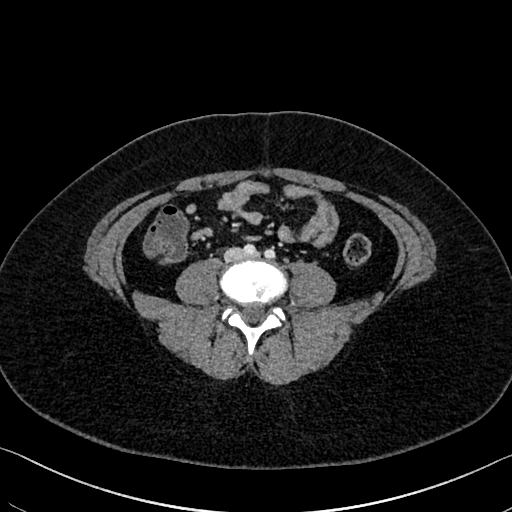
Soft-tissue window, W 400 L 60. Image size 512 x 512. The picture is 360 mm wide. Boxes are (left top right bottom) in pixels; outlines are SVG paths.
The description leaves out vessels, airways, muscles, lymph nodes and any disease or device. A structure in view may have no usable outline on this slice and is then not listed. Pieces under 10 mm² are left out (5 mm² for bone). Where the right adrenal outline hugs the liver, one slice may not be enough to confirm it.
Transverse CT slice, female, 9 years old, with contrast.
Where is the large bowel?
At (143 204 189 265); (343 232 371 269).
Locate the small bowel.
Outline M243 180L260 182L268 185L270 188L268 193H254L250 195L249 199L241 205V207L246 212H257L263 216L261 221L256 224H251L233 211L223 210L217 207L218 201L221 196L227 192H232L236 186Z; (242 236 260 241); outline M287 184H295L317 190L324 194L333 204L339 217V229L334 239L326 247L317 249L308 241L286 243L279 238L278 231L281 224L298 235L317 210L316 201L308 194L296 198L286 197L283 188Z.
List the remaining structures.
- Bone: (221 261 285 301); outline M276 308L281 310L283 313V318L280 320L277 326L266 329L260 334L251 352L248 350V343L245 334L237 326L231 325L228 319L223 316L224 312L229 309L233 314L239 315L248 327L257 328L264 322L268 316L274 312Z
- Body surface (skin): outline M281 111L311 112L337 118L380 136L435 174L481 221L510 265V387L476 423L430 445L361 465L297 469H228L132 455L85 439L32 411L0 373V263L25 226L80 175L143 134L198 116Z